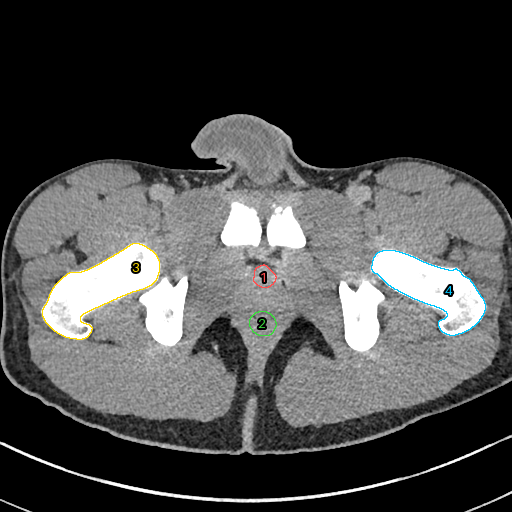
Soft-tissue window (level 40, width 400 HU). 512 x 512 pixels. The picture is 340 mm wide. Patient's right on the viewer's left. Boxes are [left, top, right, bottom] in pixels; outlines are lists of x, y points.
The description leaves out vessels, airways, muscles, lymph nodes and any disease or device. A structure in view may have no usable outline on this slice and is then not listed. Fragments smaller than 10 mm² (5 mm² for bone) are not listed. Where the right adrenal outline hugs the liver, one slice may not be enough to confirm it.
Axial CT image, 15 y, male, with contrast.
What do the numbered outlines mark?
1: prostate
2: rectum
3: right proximal femur
4: left proximal femur
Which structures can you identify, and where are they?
[{"structure": "rectum", "location": ["[249, 311, 276, 335]"]},
{"structure": "prostate", "location": ["[253, 264, 276, 287]"]},
{"structure": "right proximal femur", "location": ["outline 132,243 142,244 156,254 159,260 156,280 143,289 84,313 80,320 92,327 87,337 69,338 54,331 42,316 42,309 54,285 67,273 86,270"]},
{"structure": "left proximal femur", "location": ["outline 382,250 399,251 441,268 459,270 470,279 484,300 485,310 479,321 462,333 449,335 442,332 438,321 447,315 445,311 394,289 372,271 373,257"]},
{"structure": "other bones", "location": ["[139, 276, 187, 346]", "[221, 202, 261, 246]", "[266, 206, 305, 248]", "[339, 279, 384, 351]"]},
{"structure": "outer skin contour", "location": ["outline 234,114 256,116 276,126 287,135 297,154 315,166 347,168 388,158 421,158 464,172 493,192 510,210 511,216 511,382 378,439 338,449 287,455 190,453 126,441 67,417 12,383 1,372 0,366 0,253 1,241 21,202 46,180 96,160 133,160 166,168 197,168 202,164 194,150 198,133 209,122"]}]